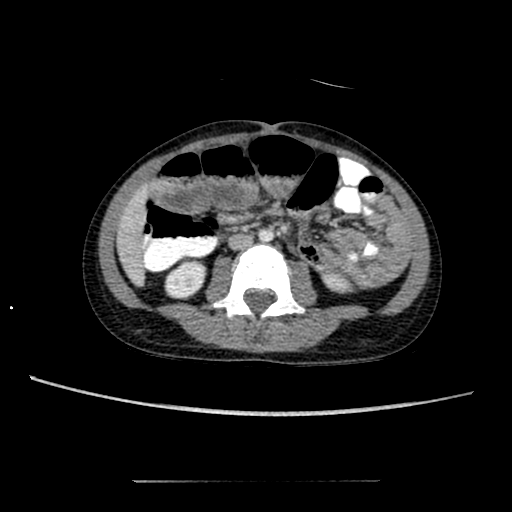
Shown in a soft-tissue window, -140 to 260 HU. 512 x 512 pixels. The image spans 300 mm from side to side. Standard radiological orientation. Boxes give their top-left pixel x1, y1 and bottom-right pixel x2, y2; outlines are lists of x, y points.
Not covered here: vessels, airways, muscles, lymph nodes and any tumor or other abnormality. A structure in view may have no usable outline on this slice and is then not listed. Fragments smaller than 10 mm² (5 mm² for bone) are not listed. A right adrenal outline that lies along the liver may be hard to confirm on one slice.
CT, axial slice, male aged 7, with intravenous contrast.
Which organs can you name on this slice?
Liver, large bowel, right kidney and small bowel.
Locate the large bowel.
Outline [274, 133, 292, 136, 337, 156, 337, 187, 328, 202, 308, 220, 313, 238, 341, 257, 342, 262, 337, 269, 355, 291, 341, 294, 326, 287, 318, 270, 298, 253, 299, 219, 287, 210, 280, 199, 267, 196, 245, 209, 212, 209, 208, 212, 219, 223, 220, 241, 209, 255, 182, 257, 164, 271, 148, 271, 142, 259, 142, 229, 148, 191, 162, 164, 183, 152].
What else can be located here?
- Liver: x1=117 y1=182 x2=146 y2=286
- Right kidney: x1=165 y1=262 x2=204 y2=297
- Small bowel: x1=216 y1=211 x2=256 y2=225; outline [340, 156, 364, 165, 379, 177, 411, 232, 412, 252, 406, 268, 395, 280, 374, 289, 360, 289, 341, 271, 345, 261, 343, 255, 324, 238, 328, 232, 341, 227, 368, 232, 362, 217, 358, 213, 344, 213, 334, 208, 327, 223, 320, 225, 314, 221, 333, 201, 341, 184]
- Bone: outline [251, 246, 268, 248, 282, 256, 288, 270, 291, 296, 303, 309, 302, 312, 294, 311, 263, 317, 262, 314, 278, 298, 271, 288, 249, 287, 244, 291, 243, 300, 251, 312, 249, 314, 228, 316, 224, 306, 214, 306, 229, 293, 239, 258]
- Body surface (skin): outline [223, 120, 251, 120, 267, 124, 299, 121, 331, 128, 373, 151, 411, 187, 431, 218, 441, 254, 437, 303, 429, 322, 411, 344, 382, 359, 341, 365, 294, 367, 251, 361, 205, 363, 140, 353, 122, 344, 102, 324, 88, 300, 82, 273, 84, 241, 98, 205, 118, 178, 149, 151, 193, 128]